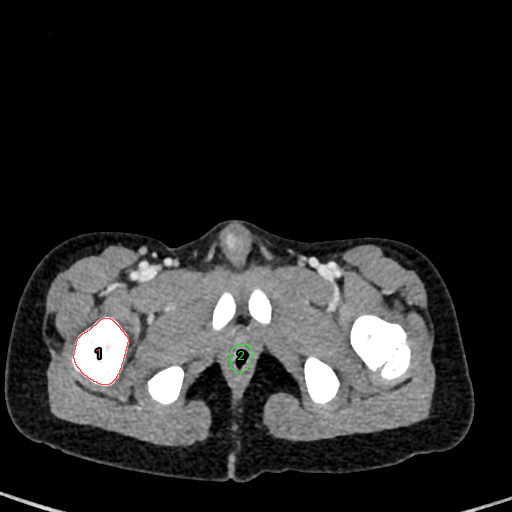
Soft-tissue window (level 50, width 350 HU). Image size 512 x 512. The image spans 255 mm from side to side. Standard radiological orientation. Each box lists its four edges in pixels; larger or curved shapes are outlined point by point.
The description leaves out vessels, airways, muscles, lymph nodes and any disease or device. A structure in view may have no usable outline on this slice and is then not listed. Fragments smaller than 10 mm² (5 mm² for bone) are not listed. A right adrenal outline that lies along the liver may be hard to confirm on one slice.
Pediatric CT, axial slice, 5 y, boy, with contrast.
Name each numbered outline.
1: upper right femur
2: rectum
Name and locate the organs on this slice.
- Upper right femur: outline (102, 318) (112, 319) (128, 338) (119, 373) (109, 384) (100, 384) (88, 378) (76, 366) (73, 358) (77, 338)
- Rectum: left=230, top=343, right=252, bottom=372
- Prostate gland: left=234, top=327, right=249, bottom=343
- Upper left femur: outline (364, 315) (374, 316) (384, 322) (399, 326) (405, 334) (404, 344) (409, 349) (408, 366) (403, 373) (393, 379) (389, 380) (383, 377) (384, 363) (373, 370) (351, 343) (351, 331) (354, 323)
- Remaining bones: left=148, top=366, right=183, bottom=404; left=212, top=293, right=235, bottom=329; left=249, top=290, right=271, bottom=323; left=304, top=357, right=339, bottom=403
- Body surface (skin): outline (232, 220) (248, 222) (297, 240) (378, 237) (402, 242) (422, 253) (436, 268) (449, 292) (469, 368) (473, 416) (462, 439) (445, 451) (415, 457) (383, 469) (341, 475) (278, 473) (243, 483) (194, 483) (117, 471) (78, 461) (27, 439) (13, 423) (2, 399) (1, 369) (18, 302) (41, 259) (58, 244) (85, 233) (128, 232) (180, 244)